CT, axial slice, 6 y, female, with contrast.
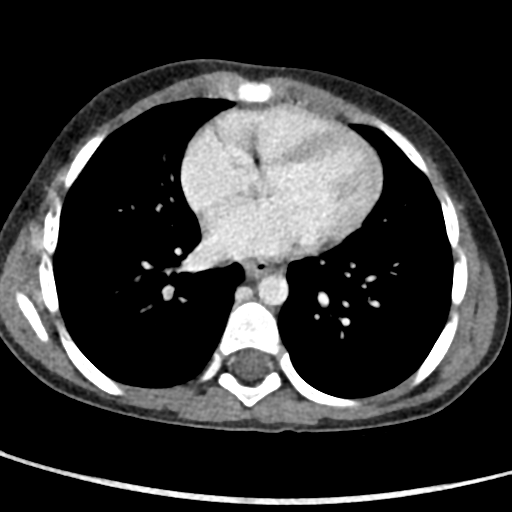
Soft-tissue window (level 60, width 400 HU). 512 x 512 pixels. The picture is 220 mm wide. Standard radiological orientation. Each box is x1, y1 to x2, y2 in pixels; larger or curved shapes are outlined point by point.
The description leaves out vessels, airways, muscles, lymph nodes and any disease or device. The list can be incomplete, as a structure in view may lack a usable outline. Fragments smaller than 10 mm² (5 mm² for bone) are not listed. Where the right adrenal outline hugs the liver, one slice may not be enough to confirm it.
Outlined structures:
[{"structure": "spinal canal", "location": ["x1=233 y1=350 x2=266 y2=379"]},
{"structure": "right lung", "location": ["outline [199, 99, 223, 100, 227, 104, 200, 119, 189, 131, 179, 151, 179, 187, 197, 223, 199, 237, 188, 251, 180, 245, 175, 246, 172, 251, 177, 260, 171, 264, 157, 265, 141, 259, 138, 262, 140, 271, 129, 280, 128, 286, 140, 284, 148, 272, 165, 276, 159, 290, 160, 299, 150, 301, 137, 311, 143, 314, 165, 302, 176, 300, 182, 305, 188, 302, 187, 297, 176, 292, 176, 284, 182, 275, 192, 276, 238, 265, 241, 278, 234, 279, 230, 273, 222, 277, 233, 286, 233, 300, 211, 354, 192, 377, 162, 387, 125, 383, 105, 373, 85, 355, 62, 314, 54, 273, 62, 211, 74, 183, 109, 136, 157, 106]"], "area": "about 60.6 cm² on this slice"},
{"structure": "left lung", "location": ["outline [363, 128, 388, 138, 429, 183, 441, 211, 449, 245, 451, 288, 443, 326, 423, 360, 391, 387, 368, 395, 342, 397, 318, 389, 297, 371, 278, 322, 290, 297, 290, 265, 314, 258, 320, 266, 326, 266, 329, 262, 325, 256, 362, 233, 380, 203, 384, 192, 384, 162, 378, 148, 360, 131] with a hole [349, 259, 358, 266, 348, 279, 341, 275, 341, 271, 347, 267] with a hole [369, 273, 376, 273, 379, 277, 363, 290, 359, 283] with a hole [318, 289, 324, 289, 330, 295, 330, 309, 335, 317, 339, 313, 352, 320, 344, 329, 344, 341, 338, 337, 339, 323, 327, 318, 326, 311, 315, 301] with a hole [368, 295, 382, 303, 378, 310, 365, 303]"], "area": "about 47.1 cm² on this slice"},
{"structure": "heart", "location": ["outline [276, 103, 305, 108, 343, 124, 369, 144, 380, 166, 379, 192, 364, 219, 329, 247, 309, 255, 252, 255, 222, 245, 204, 229, 183, 189, 182, 168, 186, 151, 207, 123, 235, 107]"], "area": "about 44.6 cm² on this slice"},
{"structure": "esophagus", "location": ["x1=249 y1=259 x2=286 y2=277"]},
{"structure": "skeleton", "location": ["outline [19, 293, 24, 295, 35, 309, 47, 335, 46, 340, 42, 340, 38, 336, 20, 308, 17, 301, 17, 294]", "x1=39 y1=255 x2=57 y2=311", "x1=41 y1=213 x2=58 y2=252", "outline [62, 330, 65, 332, 79, 351, 120, 390, 120, 393, 114, 394, 103, 390, 87, 378, 78, 369, 70, 359, 64, 347, 62, 342, 62, 336, 64, 338, 66, 336, 62, 333]", "outline [96, 137, 102, 137, 98, 145, 76, 176, 67, 186, 65, 182, 65, 177, 73, 161, 81, 149, 90, 140]", "x1=204 y1=354 x2=219 y2=379", "outline [273, 372, 276, 373, 279, 378, 280, 384, 278, 387, 267, 393, 250, 406, 246, 405, 235, 394, 225, 388, 219, 382, 221, 375, 227, 373, 231, 375, 241, 386, 255, 388, 260, 385, 268, 375]", "x1=220 y1=302 x2=278 y2=354", "x1=238 y1=83 x2=271 y2=101", "outline [285, 353, 288, 355, 291, 366, 295, 372, 308, 385, 329, 396, 348, 400, 354, 403, 352, 405, 345, 406, 328, 405, 316, 402, 306, 397, 294, 386, 280, 364, 280, 360]", "outline [380, 124, 385, 125, 404, 138, 419, 154, 427, 171, 420, 168, 407, 155, 404, 150, 385, 132, 380, 126]", "outline [454, 315, 456, 315, 457, 317, 456, 328, 446, 352, 438, 364, 424, 378, 415, 382, 421, 366, 429, 355, 445, 327, 453, 320]", "x1=442 y1=196 x2=458 y2=247", "x1=452 y1=252 x2=467 y2=303"]},
{"structure": "outer skin contour", "location": ["outline [191, 59, 298, 67, 341, 76, 406, 105, 447, 143, 473, 184, 510, 258, 511, 278, 510, 336, 488, 368, 455, 400, 426, 417, 369, 429, 321, 433, 201, 429, 130, 417, 72, 399, 37, 378, 1, 345, 1, 219, 16, 201, 45, 152, 67, 122, 105, 88, 145, 70]"]}]